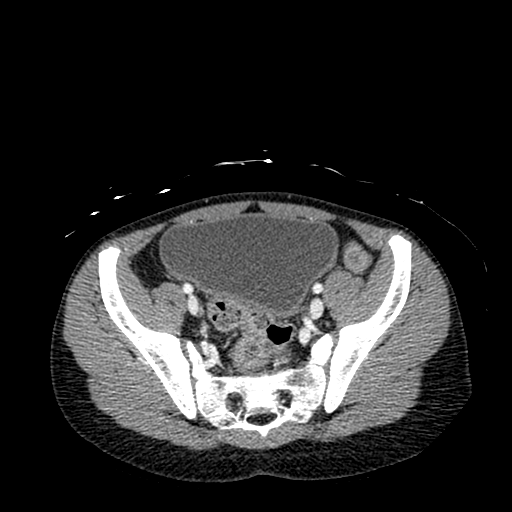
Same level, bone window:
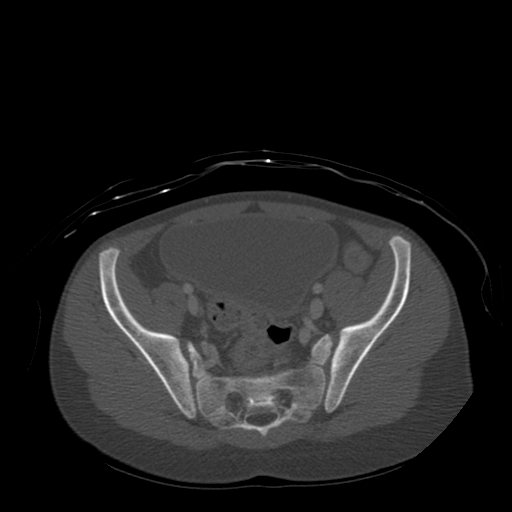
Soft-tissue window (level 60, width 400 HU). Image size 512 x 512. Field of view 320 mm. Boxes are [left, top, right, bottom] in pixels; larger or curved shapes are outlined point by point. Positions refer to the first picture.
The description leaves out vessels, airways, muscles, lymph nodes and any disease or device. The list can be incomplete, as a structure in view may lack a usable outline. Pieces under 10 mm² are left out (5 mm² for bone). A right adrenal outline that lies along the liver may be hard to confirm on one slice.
CT, axial slice, 11-year-old boy, IV and oral contrast given.
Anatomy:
Urinary bladder: outline 247,214 320,222 335,233 336,248 331,263 311,282 298,306 283,318 213,297 190,281 172,276 162,263 160,242 171,227; 50.9 cm²
Large intestine: outline 211,298 227,301 271,316 275,320 262,327 255,327 247,331 243,331 238,327 228,331 220,330 216,327 207,314 207,302; outline 351,240 357,242 365,248 372,258 371,265 365,272 361,274 356,274 349,270 344,262 343,248 345,244; 8.6 cm²
Rectum: outline 289,320 294,321 297,325 297,336 283,359 278,362 269,362 256,370 240,368 232,361 232,350 240,335 252,330 265,328 273,322; 9.0 cm²
Bones: outline 394,235 401,236 411,245 409,289 400,312 361,362 333,410 328,412 325,409 324,390 321,401 310,410 305,421 286,420 270,428 264,436 257,430 240,427 221,429 197,408 194,417 187,417 147,359 110,317 101,296 98,257 101,251 110,246 116,247 120,251 116,279 125,304 144,327 170,333 179,340 181,352 189,364 194,398 197,379 192,375 193,366 186,347 188,342 212,377 260,377 304,368 312,357 312,346 328,334 333,344 322,366 326,389 339,331 346,325 369,319 389,289 394,259 388,241 with a hole 278,388 290,389 294,394 295,400 289,408 276,404 276,395 272,392 with a hole 241,390 246,393 246,407 235,416 225,408 223,399 229,391 with a hole 270,411 274,411 277,417 269,424 257,426 246,421 251,413
Skin surface: outline 254,191 304,194 393,220 415,233 443,268 453,288 465,331 471,386 465,401 447,424 409,458 376,471 339,479 297,481 257,476 219,484 184,482 155,476 118,461 81,437 63,416 51,384 50,341 62,293 82,255 109,232 160,210 208,196